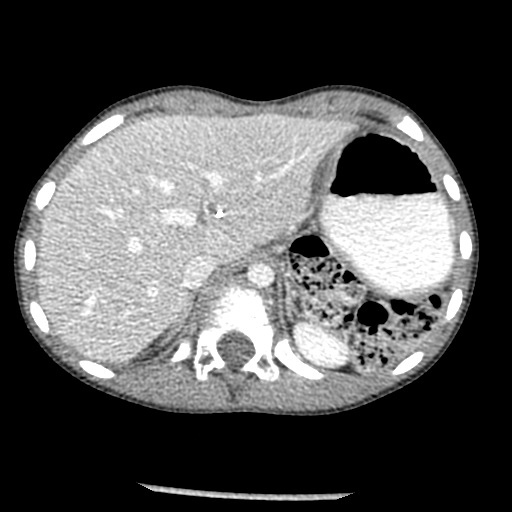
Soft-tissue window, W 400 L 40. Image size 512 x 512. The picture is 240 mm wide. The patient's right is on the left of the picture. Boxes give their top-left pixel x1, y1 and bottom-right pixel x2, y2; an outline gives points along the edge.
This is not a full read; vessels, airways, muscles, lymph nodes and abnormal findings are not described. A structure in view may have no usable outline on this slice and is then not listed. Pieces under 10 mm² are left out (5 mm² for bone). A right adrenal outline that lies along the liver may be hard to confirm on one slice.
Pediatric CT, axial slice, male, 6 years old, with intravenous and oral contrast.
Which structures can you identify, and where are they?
Spinal canal: x1=217 y1=331 x2=253 y2=369. Liver at outline [184, 114, 214, 117, 277, 114, 346, 120, 357, 125, 342, 135, 317, 162, 305, 209, 294, 223, 231, 260, 203, 252, 192, 255, 181, 269, 181, 278, 188, 292, 187, 300, 153, 339, 122, 361, 108, 362, 88, 357, 59, 336, 40, 299, 37, 252, 46, 208, 77, 162, 103, 138, 134, 122]. Stomach: outline [368, 126, 388, 130, 412, 143, 434, 169, 449, 204, 454, 230, 454, 270, 441, 287, 418, 299, 376, 289, 342, 259, 316, 218, 313, 187, 319, 168, 342, 140]. Large intestine at outline [310, 228, 317, 229, 341, 261, 376, 293, 418, 302, 433, 293, 448, 292, 448, 306, 434, 329, 386, 369, 372, 374, 359, 372, 353, 364, 352, 350, 346, 339, 307, 315, 285, 263, 284, 249, 291, 237]. Right adrenal gland: outline [194, 291, 195, 296, 185, 321, 178, 331, 167, 342, 157, 347, 171, 332, 171, 330, 168, 328, 187, 305, 190, 300, 191, 294]. Left adrenal gland: x1=283 y1=275 x2=301 y2=323. Left kidney at x1=293 y1=321 x2=350 y2=367. Bones: x1=24 y1=240 x2=36 y2=270; x1=30 y1=301 x2=48 y2=332; x1=35 y1=181 x2=55 y2=209; x1=79 y1=360 x2=113 y2=378; outline [115, 115, 122, 116, 123, 120, 120, 124, 95, 141, 88, 144, 82, 143, 85, 136, 95, 126]; x1=172 y1=342 x2=189 y2=361; outline [232, 287, 255, 293, 261, 298, 273, 334, 271, 360, 278, 369, 278, 376, 273, 380, 262, 379, 255, 372, 243, 369, 256, 352, 250, 338, 235, 328, 224, 332, 215, 343, 216, 350, 224, 362, 223, 366, 210, 369, 204, 380, 196, 375, 194, 360, 200, 334, 212, 327, 219, 327, 213, 323, 215, 321, 213, 310, 217, 307, 216, 303]; outline [284, 339, 288, 341, 288, 344, 292, 352, 295, 355, 298, 355, 299, 359, 302, 362, 322, 374, 322, 376, 319, 379, 310, 379, 298, 375, 274, 354, 274, 348, 277, 343]; x1=392 y1=351 x2=423 y2=374; x1=397 y1=116 x2=423 y2=140; x1=443 y1=174 x2=460 y2=200; x1=445 y1=289 x2=462 y2=320; x1=459 y1=231 x2=471 y2=258. Skin surface at outline [179, 85, 200, 86, 254, 100, 278, 98, 327, 85, 359, 86, 398, 100, 426, 124, 461, 177, 473, 208, 478, 236, 477, 273, 467, 311, 450, 344, 428, 370, 387, 395, 336, 413, 175, 413, 104, 393, 68, 373, 42, 349, 23, 319, 14, 279, 14, 243, 32, 188, 63, 147, 102, 110, 139, 92].